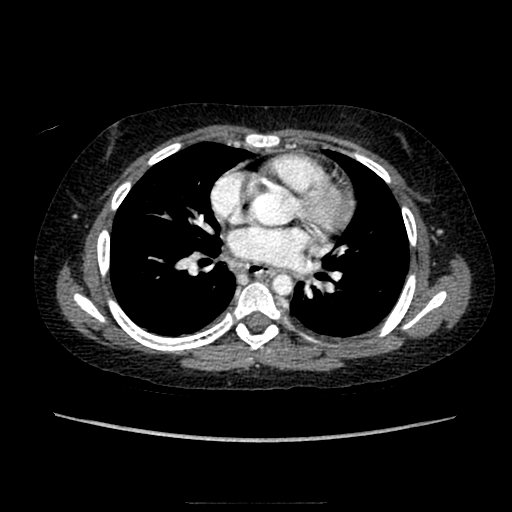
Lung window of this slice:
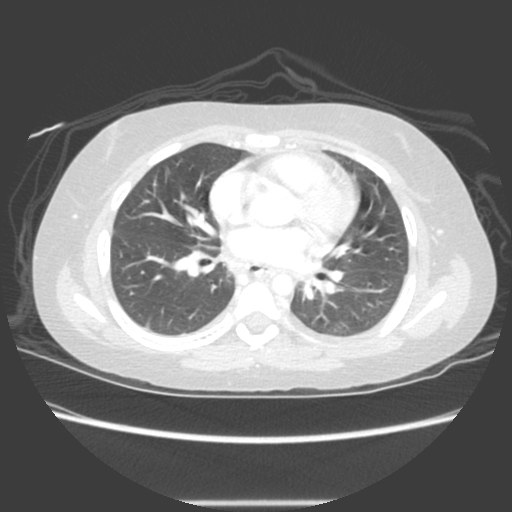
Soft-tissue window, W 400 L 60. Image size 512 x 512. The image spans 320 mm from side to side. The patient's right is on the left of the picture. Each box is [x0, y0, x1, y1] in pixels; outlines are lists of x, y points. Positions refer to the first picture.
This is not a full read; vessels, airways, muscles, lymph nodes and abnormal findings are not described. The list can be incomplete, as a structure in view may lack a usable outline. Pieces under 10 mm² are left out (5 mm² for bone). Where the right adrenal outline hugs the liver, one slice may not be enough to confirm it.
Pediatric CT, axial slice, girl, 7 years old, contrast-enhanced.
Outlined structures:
[{"structure": "spinal canal", "location": ["outline 254,314 260,314 267,319 266,327 258,332 250,329 246,323 247,317"]},
{"structure": "right lung", "location": ["outline 200,142 215,142 250,154 223,172 209,192 211,211 219,226 219,253 211,257 209,263 201,265 199,262 208,256 194,250 177,260 173,267 196,276 209,272 220,262 232,274 235,289 226,307 201,328 190,333 163,335 132,320 116,298 110,279 112,225 128,193 152,166 with a hole 189,208 204,214 204,219 216,231 213,236 188,222"]},
{"structure": "left lung", "location": ["outline 328,151 355,160 385,183 401,212 408,243 407,272 390,310 371,328 346,336 318,333 305,326 290,310 298,285 303,295 311,299 317,291 322,295 337,291 336,283 342,278 341,271 325,268 322,261 328,255 339,257 346,252 348,246 337,242 354,216 358,196 351,177 328,155"]},
{"structure": "heart", "location": ["outline 281,149 311,151 334,161 347,174 354,198 354,209 347,226 325,250 309,259 284,263 253,259 237,251 225,236 211,202 212,188 221,175 249,158"]},
{"structure": "esophagus", "location": ["outline 249,263 265,264 271,268 271,272 265,274 250,275 245,272 245,266"]},
{"structure": "bones", "location": ["outline 76,294 86,298 103,317 103,321 100,321 83,309 74,298", "outline 104,231 109,236 109,260 107,268 104,273 102,273 97,258 97,241 100,234", "outline 110,302 115,303 135,325 145,332 165,338 181,338 201,333 220,323 227,314 231,316 232,322 222,334 203,345 182,350 159,350 144,345 129,335 114,317 110,309", "outline 126,183 130,185 128,191 118,206 113,208 112,198 116,190", "outline 173,144 179,144 179,147 174,152 154,163 149,163 150,158 154,154", "outline 258,284 261,284 267,288 268,292 271,295 275,308 280,313 279,317 272,318 256,308 249,313 237,318 234,312 238,306 238,302 241,296 250,286", "outline 239,324 243,324 251,336 261,335 271,325 274,325 277,328 277,333 259,347 253,349 251,348 249,343 243,340 238,335 236,328", "outline 252,134 266,137 274,136 278,139 278,141 277,143 269,146 255,146 251,143 248,143 246,140 247,137", "outline 356,154 363,156 381,166 387,172 390,178 389,181 386,181 375,171 357,159", "outline 412,276 415,281 414,291 405,313 399,322 389,332 382,335 382,330 388,318 396,306 408,280", "outline 403,208 406,208 411,213 414,219 416,230 416,239 414,244 410,241 408,236 402,214", "outline 442,291 445,292 446,296 441,304 426,312 408,328 403,327 411,321 435,295"]},
{"structure": "skin surface", "location": ["outline 190,102 258,106 342,104 388,114 420,132 446,158 459,177 491,253 495,275 493,300 475,335 454,353 412,374 344,389 174,389 102,371 71,354 45,325 34,291 36,240 54,193 77,156 108,126 132,114"]}]